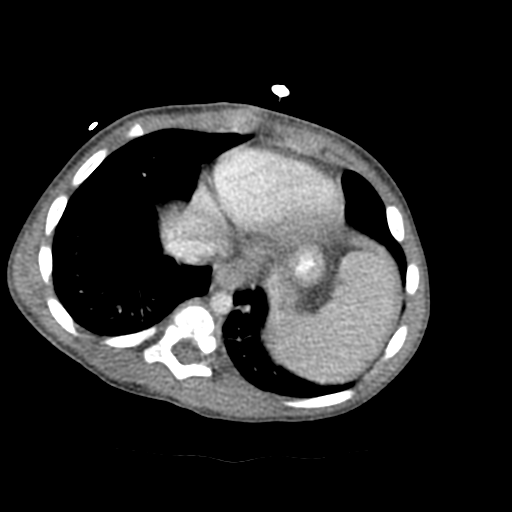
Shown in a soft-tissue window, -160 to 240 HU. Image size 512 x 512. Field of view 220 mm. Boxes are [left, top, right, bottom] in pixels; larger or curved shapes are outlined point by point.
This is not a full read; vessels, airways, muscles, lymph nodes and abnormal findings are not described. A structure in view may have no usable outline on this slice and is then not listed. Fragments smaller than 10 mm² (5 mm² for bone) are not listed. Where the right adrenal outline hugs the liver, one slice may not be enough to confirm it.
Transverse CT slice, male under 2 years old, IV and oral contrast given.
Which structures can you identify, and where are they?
Right lung at outline 169,128 219,135 219,152 201,168 189,195 167,201 156,209 162,252 179,265 209,267 209,287 203,295 182,301 160,321 145,329 119,335 94,333 75,321 54,289 52,244 56,227 72,194 112,152 135,138; 41.6 cm². Liver: [161, 208, 225, 241]; 3.1 cm². Spinal canal: [174, 339, 200, 364]. The heart is at outline 245,146 296,158 328,174 340,201 337,220 309,230 246,231 199,208 194,200 203,170 222,154; 17.9 cm². The esophagus is at outline 245,249 257,251 267,258 267,263 263,270 254,279 231,289 225,289 219,286 214,280 215,272 218,269 230,266 239,253; 2.4 cm². Left lung: outline 258,288 264,293 267,304 267,313 259,337 272,362 314,384 337,386 335,390 311,397 282,395 257,387 240,373 226,349 222,327 234,310 243,313 249,310 247,305 235,305 234,294 240,290; outline 347,170 362,176 381,199 385,208 385,219 389,232 403,252 403,273 384,245 356,229 348,222 346,198 342,187 342,176; 13.2 cm². Spleen: outline 350,250 373,252 389,262 398,285 395,315 385,341 359,375 344,382 323,383 277,362 266,342 265,329 270,315 277,309 302,315 317,311 332,294 340,262; 20.2 cm². Stomach: [284, 239, 327, 287]; 3.0 cm². Bones at [38, 246, 51, 281]; [46, 196, 66, 233]; [48, 299, 75, 333]; [73, 150, 105, 184]; [106, 329, 153, 347]; outline 189,306 199,306 210,315 213,329 209,334 215,340 215,347 210,352 205,353 192,336 181,337 175,342 170,347 170,351 179,363 182,365 201,364 211,372 208,376 189,375 180,379 162,361 147,361 145,352 160,342 168,327 176,324 175,317; [288, 391, 350, 407]; [386, 326, 406, 357]; [387, 206, 403, 240]; [406, 264, 418, 293]. Skin surface at outline 215,102 271,110 326,128 350,140 379,163 407,206 427,270 427,323 415,351 399,372 375,394 351,409 316,419 245,421 209,417 170,401 133,393 106,382 59,349 26,318 12,297 8,286 8,263 19,234 53,180 92,137 117,120 140,110.